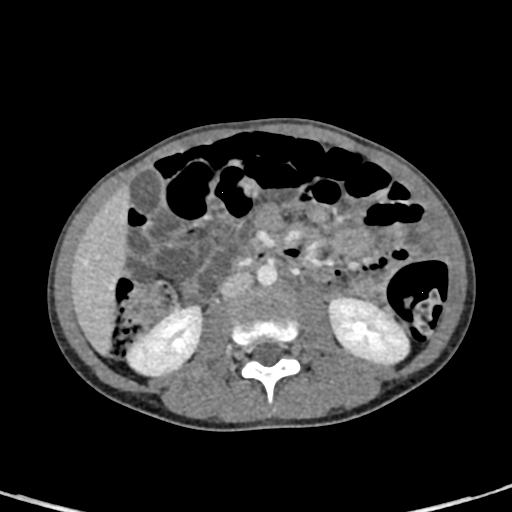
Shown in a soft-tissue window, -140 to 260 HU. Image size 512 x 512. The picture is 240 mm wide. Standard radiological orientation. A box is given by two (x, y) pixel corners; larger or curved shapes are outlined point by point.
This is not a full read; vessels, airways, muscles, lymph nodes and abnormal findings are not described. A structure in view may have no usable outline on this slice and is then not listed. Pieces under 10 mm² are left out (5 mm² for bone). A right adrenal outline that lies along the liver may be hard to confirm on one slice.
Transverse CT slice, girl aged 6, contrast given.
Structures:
[{"structure": "liver", "location": ["outline (123, 183) (126, 186) (123, 263) (113, 285) (110, 338) (104, 356) (91, 346) (76, 318) (71, 296) (71, 267) (76, 247) (86, 227)"]},
{"structure": "gallbladder", "location": ["(127, 167)-(163, 215)"]},
{"structure": "small intestine", "location": ["outline (242, 130) (249, 130) (249, 145) (256, 156) (291, 166) (310, 180) (310, 197) (324, 206) (334, 206) (341, 200) (344, 184) (366, 160) (381, 163) (419, 195) (440, 228) (447, 255) (411, 259) (397, 266) (382, 287) (388, 311) (369, 299) (354, 295) (337, 295) (325, 301) (301, 282) (294, 265) (274, 255) (270, 255) (253, 272) (239, 270) (231, 273) (206, 305) (185, 304) (177, 285) (170, 278) (144, 280) (126, 272) (123, 266) (127, 206) (152, 217) (164, 201) (164, 180) (152, 161) (181, 148) with a hole (244, 175) (260, 184) (261, 191) (257, 196) (243, 194) (238, 181)"]},
{"structure": "large intestine", "location": ["outline (122, 274) (143, 282) (168, 280) (175, 287) (181, 300) (178, 309) (156, 322) (132, 345) (126, 354) (125, 361) (111, 359) (108, 356) (113, 330) (115, 284)", "(240, 177)-(259, 196)", "outline (255, 129) (339, 146) (359, 154) (362, 162) (342, 184) (339, 200) (333, 204) (321, 203) (312, 196) (310, 178) (287, 162) (274, 161) (255, 152) (251, 144) (251, 133)", "outline (426, 259) (445, 260) (450, 267) (451, 281) (449, 297) (442, 317) (431, 337) (420, 344) (411, 337) (388, 306) (385, 286) (399, 267) (409, 262)"]},
{"structure": "right kidney", "location": ["outline (194, 305) (201, 309) (202, 325) (197, 346) (189, 358) (178, 367) (154, 376) (144, 375) (133, 369) (127, 358) (133, 346) (166, 317)"]},
{"structure": "left kidney", "location": ["outline (337, 298) (364, 300) (383, 310) (407, 336) (410, 344) (407, 355) (394, 364) (381, 365) (349, 352) (334, 335) (328, 318) (328, 305) (331, 300)"]},
{"structure": "bones", "location": ["outline (264, 322) (272, 322) (275, 325) (284, 329) (288, 326) (289, 323) (291, 323) (295, 327) (296, 334) (292, 339) (289, 340) (281, 340) (273, 336) (262, 334) (251, 338) (249, 342) (246, 344) (238, 343) (233, 338) (234, 330) (237, 327) (239, 327) (243, 332) (249, 332) (254, 327) (255, 324)", "outline (281, 359) (294, 359) (298, 362) (300, 368) (296, 373) (285, 375) (275, 382) (272, 392) (272, 398) (271, 401) (269, 401) (268, 393) (264, 384) (259, 379) (253, 377) (244, 377) (242, 375) (242, 370) (246, 364) (252, 361) (256, 361) (265, 367) (271, 367)"]},
{"structure": "skin surface", "location": ["outline (277, 119) (322, 122) (378, 144) (414, 166) (442, 194) (465, 233) (475, 273) (473, 311) (457, 349) (435, 374) (394, 401) (354, 419) (322, 426) (244, 431) (193, 429) (146, 415) (106, 397) (69, 364) (58, 346) (49, 320) (49, 267) (68, 217) (104, 175) (172, 136) (209, 125) (249, 124)"]}]